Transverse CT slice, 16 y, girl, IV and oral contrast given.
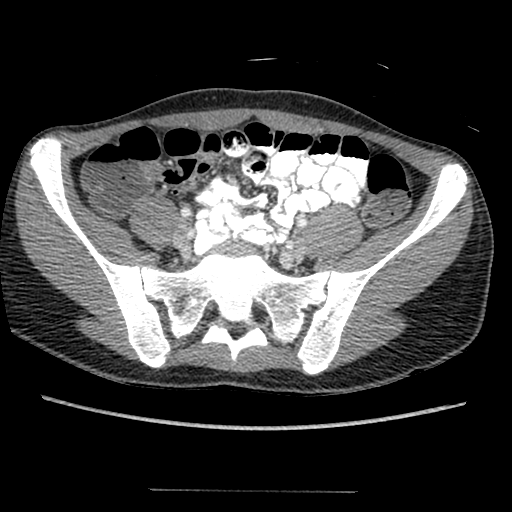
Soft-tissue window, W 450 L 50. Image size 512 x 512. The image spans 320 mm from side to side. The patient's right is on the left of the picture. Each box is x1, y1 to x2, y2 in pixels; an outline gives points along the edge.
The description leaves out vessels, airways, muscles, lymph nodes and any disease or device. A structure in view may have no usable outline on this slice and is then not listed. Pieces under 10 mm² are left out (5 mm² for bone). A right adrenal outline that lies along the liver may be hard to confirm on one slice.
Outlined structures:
| Structure | Location |
|---|---|
| Small bowel | outline [253, 120, 286, 131, 357, 135, 368, 148, 361, 199, 357, 204, 332, 201, 312, 213, 299, 211, 288, 235, 277, 245, 257, 245, 233, 237, 207, 253, 197, 255, 193, 250, 193, 194, 172, 197, 159, 180, 165, 133, 170, 128, 182, 126, 202, 132, 221, 132, 240, 128] |
| Large bowel | outline [141, 125, 154, 129, 162, 147, 161, 157, 153, 168, 153, 189, 125, 217, 106, 217, 91, 205, 82, 188, 82, 163, 97, 146, 112, 142, 121, 132]; outline [375, 148, 386, 150, 401, 161, 411, 182, 413, 202, 409, 211, 398, 221, 386, 227, 371, 229, 362, 221, 361, 211, 365, 201, 368, 162, 370, 154] |
| Bone | outline [47, 138, 60, 143, 64, 196, 74, 221, 96, 251, 114, 264, 137, 265, 141, 269, 145, 266, 169, 273, 190, 270, 213, 251, 230, 257, 254, 256, 276, 272, 290, 277, 304, 277, 320, 271, 364, 270, 384, 258, 418, 226, 430, 205, 444, 166, 459, 165, 467, 181, 463, 195, 446, 216, 396, 253, 365, 283, 342, 329, 337, 351, 321, 371, 308, 373, 298, 352, 313, 315, 323, 306, 324, 300, 317, 304, 308, 303, 301, 310, 303, 322, 291, 340, 273, 340, 264, 347, 244, 347, 234, 360, 226, 343, 203, 343, 198, 339, 198, 331, 206, 332, 213, 325, 224, 328, 233, 340, 257, 327, 271, 331, 273, 322, 270, 314, 266, 306, 254, 297, 248, 323, 243, 319, 227, 319, 216, 301, 210, 299, 193, 329, 177, 337, 165, 317, 162, 299, 147, 295, 146, 299, 155, 308, 169, 345, 164, 362, 154, 367, 142, 361, 131, 345, 124, 317, 106, 275, 87, 247, 51, 206, 30, 163, 32, 147] |
| Body surface (skin) | outline [204, 88, 293, 90, 315, 94, 459, 155, 479, 184, 493, 234, 486, 310, 473, 341, 458, 354, 433, 367, 384, 385, 340, 394, 303, 396, 229, 386, 159, 389, 127, 385, 76, 367, 19, 337, 12, 329, 1, 297, 1, 214, 14, 172, 28, 143, 48, 128, 105, 120, 168, 96] |